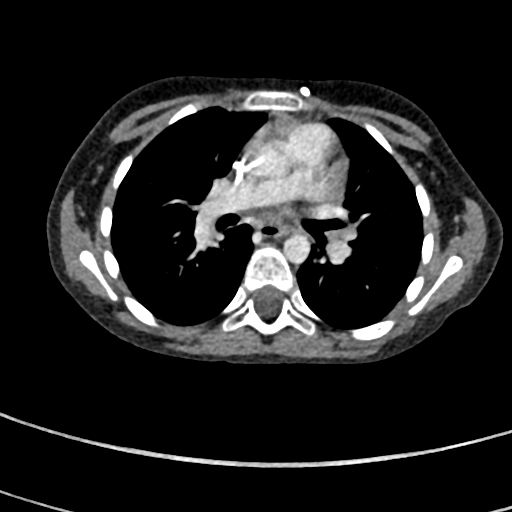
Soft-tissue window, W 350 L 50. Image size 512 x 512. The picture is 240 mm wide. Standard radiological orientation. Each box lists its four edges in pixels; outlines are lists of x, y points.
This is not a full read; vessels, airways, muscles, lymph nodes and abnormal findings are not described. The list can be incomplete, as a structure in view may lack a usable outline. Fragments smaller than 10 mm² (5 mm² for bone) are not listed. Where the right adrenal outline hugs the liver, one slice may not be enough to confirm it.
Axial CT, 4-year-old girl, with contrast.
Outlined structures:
Right lung: outline (209, 108) (237, 114) (257, 112) (264, 119) (243, 142) (228, 171) (211, 179) (207, 192) (197, 203) (193, 198) (173, 197) (159, 205) (163, 208) (179, 204) (195, 213) (191, 233) (195, 244) (183, 262) (177, 265) (177, 276) (182, 274) (184, 265) (200, 253) (211, 250) (224, 252) (226, 249) (222, 243) (227, 231) (242, 225) (247, 225) (251, 231) (251, 252) (233, 296) (220, 311) (196, 323) (173, 323) (153, 313) (126, 282) (112, 244) (114, 205) (122, 181) (148, 145) (179, 120) with a hole (179, 229) (182, 234) (178, 242) (168, 244) (170, 236)
Spinal canal: outline (266, 287) (270, 287) (277, 290) (281, 296) (281, 309) (277, 315) (271, 318) (266, 318) (260, 315) (257, 312) (254, 305) (255, 294)
Esophagus: left=259, top=223, right=282, bottom=238
Thymus: left=275, top=113, right=298, bottom=136
Left lung: outline (335, 119) (364, 130) (393, 159) (411, 185) (421, 215) (421, 247) (411, 280) (385, 314) (360, 327) (339, 327) (323, 319) (304, 300) (298, 282) (298, 271) (309, 259) (315, 266) (342, 266) (354, 253) (351, 243) (358, 237) (360, 225) (377, 213) (359, 213) (346, 205) (352, 158) (331, 124)
Bones: outline (83, 251) (88, 251) (93, 256) (102, 277) (116, 296) (115, 299) (111, 298) (107, 290) (96, 275) (80, 260) (80, 254); left=100, top=207, right=111, bottom=236; left=104, top=251, right=118, bottom=277; left=113, top=157, right=131, bottom=187; left=125, top=298, right=154, bottom=325; left=169, top=105, right=195, bottom=123; outline (248, 300) (252, 301) (255, 313) (260, 320) (267, 325) (272, 324) (278, 318) (282, 311) (284, 301) (287, 300) (295, 312) (313, 323) (313, 332) (306, 333) (291, 324) (287, 324) (272, 333) (264, 333) (248, 323) (234, 329) (225, 330) (223, 327) (225, 320) (243, 308); left=225, top=288, right=245, bottom=311; outline (256, 92) (294, 94) (303, 100) (305, 106) (298, 110) (273, 109) (271, 107) (248, 109) (244, 107) (244, 104) (249, 96); outline (264, 248) (272, 248) (277, 250) (282, 255) (283, 261) (287, 265) (286, 266) (289, 269) (291, 275) (291, 286) (286, 290) (280, 289) (271, 283) (266, 283) (254, 289) (249, 289) (245, 285) (247, 271) (252, 257) (258, 250); outline (297, 290) (303, 302) (315, 315) (316, 318) (301, 311) (295, 305) (292, 297); outline (384, 321) (390, 321) (392, 322) (392, 325) (384, 334) (379, 337) (371, 339) (360, 339) (354, 336) (354, 331); outline (367, 125) (373, 127) (382, 135) (389, 145) (391, 151) (386, 149) (369, 132) (366, 127); left=406, top=277, right=423, bottom=301; outline (452, 256) (457, 256) (461, 259) (461, 267) (457, 271) (445, 278) (429, 296) (423, 306) (414, 314) (411, 314) (409, 311) (434, 286) (447, 261); left=416, top=185, right=429, bottom=215; left=422, top=234, right=433, bottom=263
Skin surface: outline (180, 75) (347, 79) (376, 84) (410, 100) (434, 123) (499, 218) (501, 251) (485, 286) (471, 302) (418, 344) (391, 357) (360, 364) (236, 364) (191, 360) (142, 349) (107, 331) (76, 303) (54, 272) (46, 233) (48, 210) (68, 161) (101, 116) (134, 89)